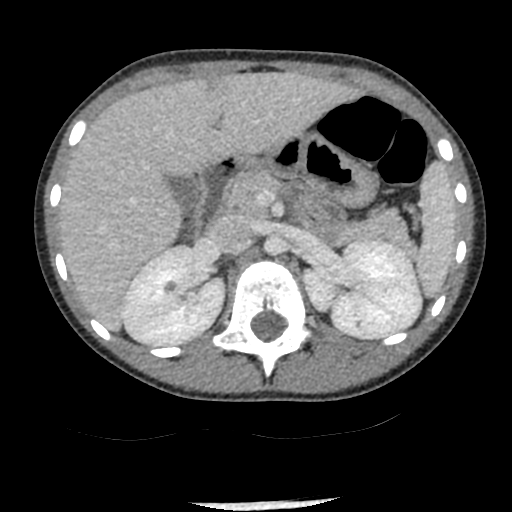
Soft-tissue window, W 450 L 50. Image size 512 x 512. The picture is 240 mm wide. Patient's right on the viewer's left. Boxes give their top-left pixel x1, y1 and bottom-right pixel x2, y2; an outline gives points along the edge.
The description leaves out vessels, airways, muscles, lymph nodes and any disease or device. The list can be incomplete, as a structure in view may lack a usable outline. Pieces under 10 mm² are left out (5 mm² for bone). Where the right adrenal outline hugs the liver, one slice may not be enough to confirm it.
CT, axial slice, female aged 7, contrast-enhanced.
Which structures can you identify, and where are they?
[{"structure": "vertebral canal", "location": ["outline [268, 309, 280, 312, 286, 318, 287, 326, 276, 339, 271, 341, 264, 341, 256, 336, 252, 331, 250, 321, 257, 312]"]},
{"structure": "liver", "location": ["outline [249, 72, 302, 74, 363, 91, 335, 103, 306, 126, 259, 153, 233, 150, 210, 160, 193, 174, 168, 172, 163, 182, 178, 211, 175, 236, 145, 260, 131, 277, 121, 299, 120, 330, 112, 332, 93, 316, 82, 301, 68, 268, 61, 239, 61, 196, 78, 144, 102, 110, 139, 90, 183, 80]"]},
{"structure": "gallbladder", "location": ["outline [169, 174, 187, 175, 194, 178, 197, 182, 198, 197, 195, 204, 190, 210, 182, 211, 176, 204, 166, 183, 166, 177]"]},
{"structure": "spleen", "location": ["outline [434, 160, 443, 163, 451, 182, 457, 233, 453, 259, 445, 282, 437, 295, 429, 299, 422, 293, 417, 255, 422, 240, 420, 188, 424, 173]"]},
{"structure": "stomach", "location": ["outline [299, 133, 319, 136, 375, 173, 378, 177, 378, 189, 373, 202, 362, 209, 346, 207, 324, 195, 304, 179, 282, 179, 256, 165, 256, 156, 264, 155, 286, 138]"]},
{"structure": "pancreas", "location": ["outline [257, 170, 263, 170, 270, 173, 281, 183, 279, 190, 276, 193, 265, 189, 257, 195, 257, 202, 269, 209, 271, 219, 248, 214, 224, 215, 232, 187, 237, 179, 243, 174]", "outline [389, 206, 396, 206, 399, 209, 406, 222, 409, 237, 417, 244, 413, 260, 401, 246, 379, 237, 364, 237, 348, 242, 343, 241, 344, 231, 350, 222, 354, 220, 362, 221, 373, 213]"]},
{"structure": "duodenum", "location": ["outline [231, 153, 250, 154, 253, 157, 255, 167, 252, 170, 241, 173, 233, 181, 221, 213, 213, 222, 207, 234, 196, 239, 194, 235, 194, 217, 201, 197, 200, 172, 210, 163]"]},
{"structure": "small bowel", "location": ["outline [293, 180, 305, 182, 319, 194, 347, 211, 349, 216, 341, 233, 340, 245, 332, 246, 327, 244, 315, 234, 287, 218, 286, 204, 280, 192, 285, 181]"]},
{"structure": "large bowel", "location": ["x1=174 y1=212 x2=194 y2=246", "outline [367, 93, 406, 112, 423, 126, 429, 151, 425, 169, 415, 183, 405, 186, 384, 184, 374, 168, 313, 130, 313, 124, 332, 108]"]},
{"structure": "right kidney", "location": ["outline [179, 244, 190, 247, 225, 282, 221, 311, 202, 334, 187, 343, 138, 343, 123, 324, 122, 306, 126, 292, 150, 259]"]},
{"structure": "left kidney", "location": ["outline [366, 239, 389, 242, 406, 254, 422, 299, 421, 313, 409, 327, 376, 339, 354, 337, 336, 328, 329, 314, 313, 307, 302, 275, 303, 269, 309, 267, 328, 282, 338, 285, 341, 282, 342, 252, 351, 243]"]},
{"structure": "bone", "location": ["x1=49 y1=184 x2=61 y2=206", "x1=55 y1=254 x2=66 y2=279", "x1=69 y1=121 x2=85 y2=145", "x1=91 y1=319 x2=110 y2=339", "x1=151 y1=346 x2=180 y2=357", "outline [262, 261, 279, 264, 291, 274, 305, 311, 302, 326, 308, 332, 297, 349, 280, 355, 274, 361, 269, 374, 266, 374, 263, 361, 256, 353, 226, 349, 213, 341, 215, 336, 228, 327, 232, 318, 235, 290, 240, 276, 246, 268] with a hole [264, 305, 280, 314, 288, 325, 280, 336, 270, 342, 260, 340, 250, 327, 252, 318, 263, 310]", "x1=384 y1=333 x2=406 y2=344", "x1=431 y1=296 x2=445 y2=316", "x1=437 y1=139 x2=452 y2=160", "x1=454 y1=183 x2=466 y2=202", "x1=455 y1=241 x2=466 y2=262"]},
{"structure": "body surface (skin)", "location": ["outline [197, 48, 323, 51, 372, 60, 394, 71, 422, 93, 463, 142, 477, 171, 485, 208, 485, 250, 481, 270, 473, 293, 453, 328, 430, 353, 400, 376, 371, 391, 327, 401, 212, 401, 182, 397, 149, 385, 106, 360, 77, 334, 59, 309, 44, 279, 34, 235, 36, 188, 53, 140, 71, 113, 120, 69, 153, 54]"]}]